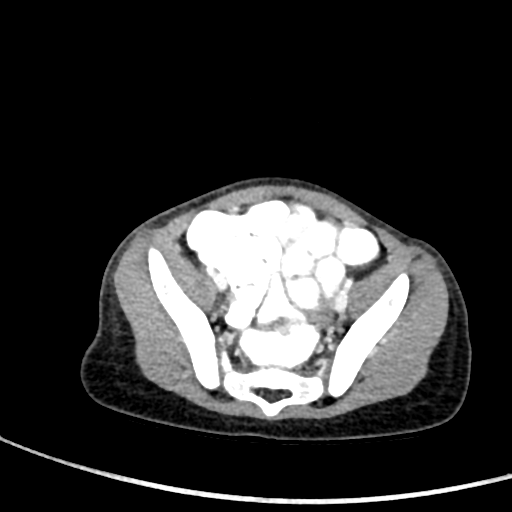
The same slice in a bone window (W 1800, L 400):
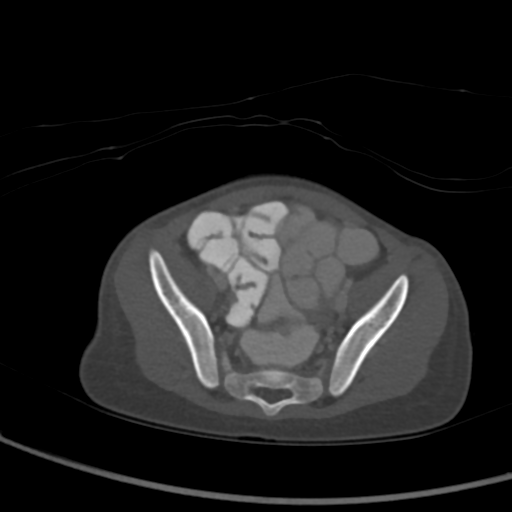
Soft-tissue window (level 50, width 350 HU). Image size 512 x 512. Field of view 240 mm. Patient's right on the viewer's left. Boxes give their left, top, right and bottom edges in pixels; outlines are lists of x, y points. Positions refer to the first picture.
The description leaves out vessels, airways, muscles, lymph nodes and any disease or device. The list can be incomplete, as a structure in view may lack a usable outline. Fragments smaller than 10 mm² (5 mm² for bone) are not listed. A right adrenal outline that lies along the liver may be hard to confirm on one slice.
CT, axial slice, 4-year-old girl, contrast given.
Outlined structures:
| Structure | Location |
|---|---|
| Small bowel | outline (266, 200) (295, 202) (339, 224) (364, 228) (377, 240) (379, 252) (373, 261) (365, 265) (347, 264) (336, 292) (313, 310) (298, 307) (288, 294) (282, 273) (278, 269) (272, 270) (252, 318) (239, 328) (226, 320) (234, 302) (228, 279) (217, 268) (200, 261) (186, 241) (186, 232) (194, 216) (202, 210) (238, 210) |
| Rectum | outline (292, 321) (307, 323) (318, 331) (319, 340) (311, 355) (302, 363) (287, 368) (257, 367) (251, 363) (239, 344) (240, 336) (244, 330) (251, 327) (265, 328) |
| Large bowel | outline (274, 271) (277, 271) (281, 276) (287, 297) (291, 303) (303, 313) (306, 321) (301, 319) (291, 319) (263, 326) (257, 326) (255, 324) (254, 319) (256, 312) (264, 295) (268, 279) (271, 273) |
| Gonad | left=315, top=301, right=334, bottom=327 |
| Bone | outline (151, 248) (156, 249) (162, 255) (176, 283) (202, 311) (208, 321) (214, 336) (217, 358) (219, 384) (214, 388) (204, 386) (197, 378) (190, 353) (180, 331) (153, 288) (148, 262); outline (223, 352) (231, 369) (239, 374) (249, 374) (261, 369) (278, 368) (303, 378) (318, 377) (321, 380) (323, 390) (315, 399) (305, 403) (285, 405) (276, 414) (267, 415) (256, 403) (239, 399) (225, 387) (224, 378) (226, 372) (222, 365) with a hole (251, 385) (287, 388) (292, 391) (293, 395) (290, 398) (271, 404) (251, 393) (248, 390); outline (402, 273) (408, 279) (408, 292) (397, 318) (366, 356) (349, 386) (341, 394) (332, 395) (328, 387) (338, 346) (355, 321) (383, 295) |
| Body surface (skin) | outline (262, 174) (294, 176) (324, 186) (427, 243) (444, 259) (463, 296) (471, 345) (467, 391) (460, 407) (448, 420) (404, 435) (338, 444) (296, 445) (253, 437) (221, 439) (189, 433) (108, 409) (87, 392) (81, 377) (82, 359) (96, 326) (104, 270) (121, 241) (139, 224) (163, 210) (229, 182) |